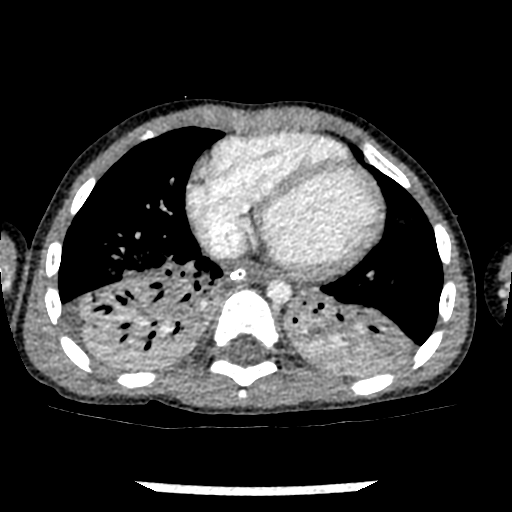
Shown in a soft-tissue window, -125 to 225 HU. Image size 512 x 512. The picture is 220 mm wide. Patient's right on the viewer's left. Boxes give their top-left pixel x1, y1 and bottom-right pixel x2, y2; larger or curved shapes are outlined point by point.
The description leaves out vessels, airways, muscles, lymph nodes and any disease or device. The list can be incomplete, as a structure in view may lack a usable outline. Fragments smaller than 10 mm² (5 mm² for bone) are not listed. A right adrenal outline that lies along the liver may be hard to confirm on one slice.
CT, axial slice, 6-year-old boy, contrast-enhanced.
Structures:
Vertebral canal: outline [241, 334, 253, 336, 261, 344, 261, 356, 254, 363, 248, 365, 239, 365, 234, 363, 227, 354, 227, 346, 229, 342, 233, 338]
Right lung: outline [192, 126, 222, 133, 191, 165, 183, 193, 183, 211, 189, 231, 200, 254, 211, 266, 198, 268, 194, 258, 179, 263, 172, 253, 159, 251, 157, 253, 163, 260, 158, 265, 146, 267, 142, 265, 142, 259, 150, 253, 148, 248, 131, 256, 134, 266, 124, 267, 119, 278, 62, 300, 58, 282, 64, 240, 94, 187, 135, 146, 167, 132] with a hole [161, 197, 174, 212, 172, 216, 157, 208] with a hole [117, 245, 126, 247, 122, 262, 109, 256, 119, 252, 115, 248]
Left lung: outline [367, 165, 396, 182, 421, 209, 433, 231, 441, 263, 441, 290, 433, 328, 421, 343, 417, 343, 381, 309, 355, 301, 341, 301, 324, 290, 325, 286, 354, 269, 376, 247, 386, 231, 388, 202] with a hole [397, 215, 410, 215, 414, 221, 398, 229, 393, 221]; x1=353 y1=149 x2=362 y2=162
Heart: outline [265, 131, 303, 131, 327, 136, 341, 144, 376, 185, 382, 201, 382, 216, 375, 238, 367, 252, 339, 275, 317, 281, 295, 280, 256, 259, 213, 252, 197, 239, 188, 214, 189, 183, 196, 164, 221, 140]
Esophagus: outline [239, 259, 249, 259, 257, 262, 263, 269, 262, 274, 256, 278, 246, 281, 234, 282, 229, 280, 226, 275, 226, 268, 230, 263]
Bone: x1=45 y1=242 x2=61 y2=276; x1=45 y1=288 x2=61 y2=323; x1=61 y1=337 x2=90 y2=371; x1=70 y1=178 x2=94 y2=213; x1=118 y1=372 x2=154 y2=387; x1=143 y1=131 x2=153 y2=138; outline [220, 360, 226, 361, 242, 368, 255, 366, 263, 362, 271, 362, 275, 365, 276, 369, 271, 373, 258, 377, 248, 385, 240, 385, 228, 375, 212, 371, 212, 365]; outline [243, 290, 254, 292, 269, 308, 277, 334, 277, 339, 269, 347, 253, 334, 247, 332, 239, 332, 223, 345, 220, 346, 217, 344, 215, 334, 223, 306, 226, 300, 233, 294]; x1=239 y1=390 x2=245 y2=397; outline [384, 374, 389, 374, 392, 376, 392, 380, 387, 386, 378, 391, 369, 394, 357, 394, 352, 388, 352, 386, 360, 380]; outline [366, 144, 372, 146, 393, 164, 406, 177, 409, 182, 409, 186, 403, 186, 372, 164, 364, 152, 366, 149]; x1=413 y1=332 x2=442 y2=368; x1=435 y1=225 x2=450 y2=263; x1=439 y1=282 x2=455 y2=320
Body surface (skin): outline [195, 98, 238, 103, 300, 100, 350, 112, 388, 136, 427, 173, 451, 209, 469, 250, 477, 259, 484, 260, 510, 244, 511, 282, 507, 299, 510, 303, 485, 314, 478, 321, 463, 359, 444, 381, 418, 395, 353, 409, 221, 417, 153, 402, 88, 405, 64, 397, 32, 374, 1, 307, 4, 303, 0, 282, 1, 229, 32, 228, 43, 216, 74, 161, 109, 130, 149, 108]